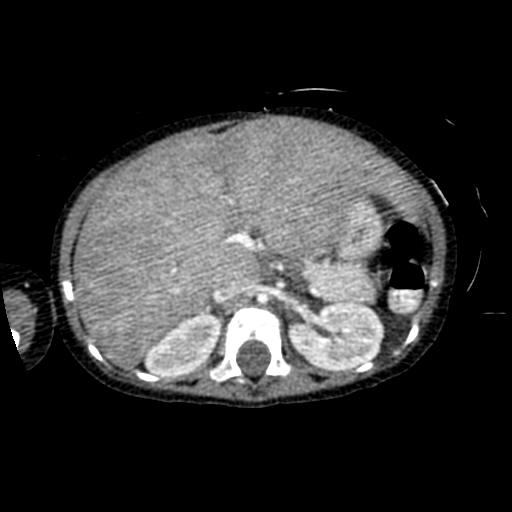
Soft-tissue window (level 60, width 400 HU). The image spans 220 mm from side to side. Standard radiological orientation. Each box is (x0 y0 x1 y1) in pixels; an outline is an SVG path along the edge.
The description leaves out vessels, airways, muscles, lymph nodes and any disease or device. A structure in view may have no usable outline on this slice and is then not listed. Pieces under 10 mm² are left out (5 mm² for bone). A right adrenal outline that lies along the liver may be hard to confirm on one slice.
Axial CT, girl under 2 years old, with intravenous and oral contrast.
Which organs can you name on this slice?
Vertebral canal, liver, stomach, pancreas, large bowel, right adrenal, right kidney and left kidney.
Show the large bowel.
Outline M399 218L409 219L417 224L421 235L419 256L426 269V288L423 300L418 309L410 315L393 313L386 307V288L391 255L385 240V231L391 221Z.
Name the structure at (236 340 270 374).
Vertebral canal.
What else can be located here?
Liver: outline M260 119L303 124L365 148L385 162L408 186L421 207L422 220L410 216L376 192L363 191L353 201L330 253L290 257L256 239L250 246L262 273L260 281L250 285L217 287L206 303L151 342L135 365L121 368L113 364L85 326L73 285L76 243L96 194L115 171L160 146L193 135L223 132L240 123Z
Stomach: (335 197 384 261)
Pancreas: outline M308 258H319L342 263L364 262L368 264L379 289L377 302L324 301L319 299L308 289L303 278L302 268Z
Right adrenal: (198 304 212 314)
Right kidney: outline M207 314L217 317L221 324V330L215 347L200 366L189 373L178 376H160L145 368L144 357L146 353L163 335L187 318Z
Left kidney: outline M335 302H354L369 306L378 315L384 333L379 351L372 359L350 369L329 371L313 365L293 347L288 328L291 322H299L324 337L330 336L331 333L320 322L318 312L323 306Z
Bone: (12 332 18 341); (63 281 73 300); (90 347 99 358); (137 372 157 381); outline M241 309L246 311L266 310L277 319L281 357L290 368L285 375L266 373L271 361V353L265 343L252 337L244 341L236 353L235 361L240 369V375L219 381L211 377L210 372L216 369L225 357L228 325L235 313Z; (358 363 371 371); (406 324 417 343)
Body surface (skin): outline M284 104L320 106L367 124L410 158L435 183L447 203L457 248L453 292L437 337L412 366L377 385L332 399L243 408L136 397L100 382L61 348H54L34 360L21 353L1 305V267L15 265L37 269L46 263L54 229L66 200L98 160L122 142L173 120Z